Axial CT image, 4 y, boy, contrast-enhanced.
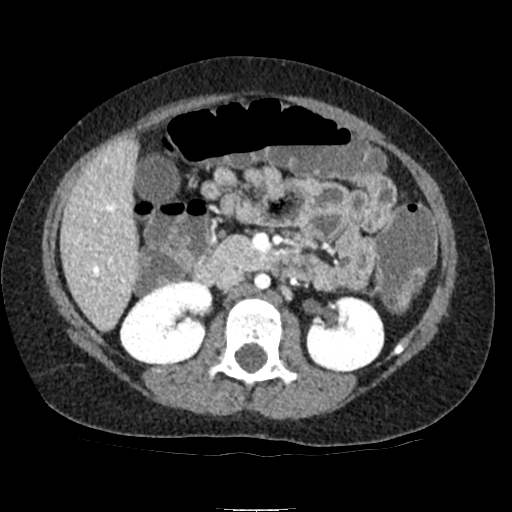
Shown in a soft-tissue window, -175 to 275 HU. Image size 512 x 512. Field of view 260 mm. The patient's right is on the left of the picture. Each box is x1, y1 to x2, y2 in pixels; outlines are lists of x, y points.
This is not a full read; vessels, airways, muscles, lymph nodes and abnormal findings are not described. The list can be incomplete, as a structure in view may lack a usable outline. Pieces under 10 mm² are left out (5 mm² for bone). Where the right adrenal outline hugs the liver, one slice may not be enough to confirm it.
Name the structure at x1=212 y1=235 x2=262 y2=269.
Pancreas.
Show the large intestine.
Outline [191, 197, 202, 198, 209, 209, 207, 229, 210, 246, 207, 254, 186, 277, 141, 296, 135, 295, 133, 285, 144, 240, 143, 225, 134, 213, 134, 203, 143, 200, 162, 204]; outline [263, 96, 275, 96, 287, 104, 306, 106, 344, 125, 384, 152, 387, 159, 385, 170, 376, 175, 347, 179, 296, 176, 266, 161, 240, 169, 226, 164, 197, 165, 169, 155, 160, 145, 158, 138, 166, 122, 180, 112, 211, 107, 229, 100, 245, 103]; outline [407, 203, 421, 204, 433, 215, 436, 226, 436, 262, 427, 271, 418, 293, 415, 293, 411, 281, 408, 280, 402, 285, 397, 305, 390, 312, 375, 287, 376, 260, 373, 243, 392, 212].
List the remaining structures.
- Spinal canal: x1=236 y1=343 x2=266 y2=371
- Liver: outline [129, 137, 137, 141, 131, 176, 137, 256, 129, 298, 113, 327, 104, 331, 87, 317, 69, 287, 61, 258, 61, 225, 68, 198, 84, 170, 108, 146]
- Gallbladder: x1=133 y1=156 x2=179 y2=202
- Spleen: x1=398 y1=282 x2=412 y2=311
- Duodenum: x1=192 y1=260 x2=223 y2=285; x1=260 y1=254 x2=319 y2=280
- Small intestine: outline [265, 165, 276, 168, 282, 177, 331, 180, 348, 190, 354, 187, 353, 181, 360, 178, 387, 176, 392, 179, 397, 198, 381, 228, 371, 234, 373, 264, 364, 287, 319, 291, 313, 286, 314, 271, 322, 262, 334, 266, 342, 264, 332, 238, 319, 239, 297, 225, 264, 226, 238, 221, 224, 212, 219, 200, 208, 199, 200, 193, 201, 184, 211, 180, 218, 168, 228, 168, 243, 182, 244, 170]
- Right kidney: outline [186, 281, 202, 284, 211, 297, 209, 308, 205, 312, 194, 314, 186, 311, 174, 320, 176, 323, 197, 320, 202, 324, 204, 332, 199, 347, 189, 357, 169, 363, 150, 363, 133, 357, 120, 338, 120, 329, 126, 315, 150, 292]
- Left kidney: outline [343, 297, 362, 300, 375, 310, 382, 324, 383, 343, 378, 354, 367, 364, 356, 369, 339, 371, 325, 367, 311, 357, 307, 347, 307, 335, 312, 325, 317, 324, 324, 329, 329, 329, 338, 324, 336, 302]
- Bones: outline [247, 299, 263, 300, 271, 304, 279, 314, 281, 334, 277, 347, 278, 357, 284, 368, 296, 375, 287, 383, 280, 376, 248, 383, 221, 370, 210, 374, 210, 370, 221, 362, 225, 353, 226, 327, 230, 311, 239, 302] with a hole [252, 341, 264, 348, 267, 361, 259, 370, 249, 374, 237, 364, 234, 352, 244, 343]
- Skin surface: outline [234, 55, 282, 58, 310, 64, 382, 94, 410, 113, 435, 137, 467, 182, 479, 208, 491, 252, 495, 293, 493, 329, 485, 363, 474, 385, 452, 410, 429, 426, 389, 441, 339, 447, 308, 447, 244, 437, 131, 437, 92, 429, 67, 418, 47, 402, 34, 382, 1, 300, 0, 272, 1, 246, 30, 180, 68, 130, 112, 94, 182, 64]